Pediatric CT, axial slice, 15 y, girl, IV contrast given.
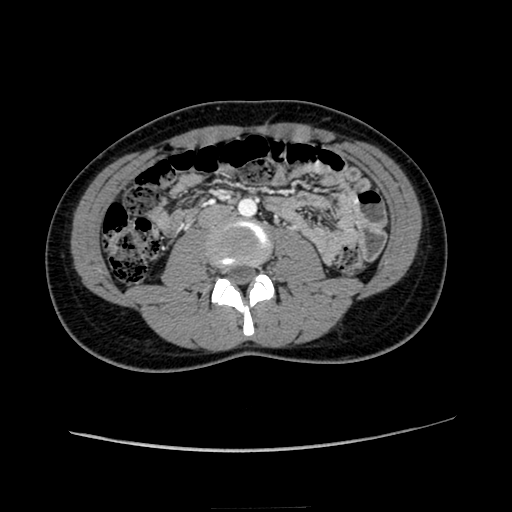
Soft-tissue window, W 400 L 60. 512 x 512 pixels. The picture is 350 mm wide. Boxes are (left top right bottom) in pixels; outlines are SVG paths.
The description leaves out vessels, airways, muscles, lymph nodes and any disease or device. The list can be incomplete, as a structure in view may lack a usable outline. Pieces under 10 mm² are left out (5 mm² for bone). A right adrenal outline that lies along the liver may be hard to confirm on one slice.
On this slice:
Small bowel: outline M249 133L322 146L342 155L357 168L381 195L385 205L387 224L383 229L387 237L377 257L367 261L359 245L344 242L332 263L326 265L309 239L265 208L264 196L287 197L301 190L324 196L334 204L340 190L333 185L321 184L320 176L313 172L295 177L285 185H258L244 183L226 171H219L171 196L165 205L168 213L177 208L190 209L199 198L206 197L200 210L183 222L171 237L166 236L153 220L133 214L128 209L122 193L131 186L139 172L159 159L174 152L219 144Z
Large bowel: outline M113 200L121 201L131 217L146 218L153 222L158 229V254L147 260V272L144 278L136 283H124L115 278L102 247V219L107 206Z; (336 244 364 273)
Bone: outline M218 279H226L239 292L242 303L245 306H247L252 319L253 333L251 335H246L243 332L244 314L242 312L233 306H228L225 304L220 305L217 302L212 301V293Z; (221 258 233 264); (249 274 273 306); (251 227 266 244)
Body surface (skin): outline M220 100H301L333 108L376 129L419 167L443 216L447 262L437 303L427 321L411 338L375 357L348 363H304L245 355L196 369L152 373L103 361L69 335L54 309L45 266L48 229L62 195L88 163L129 132L175 110Z